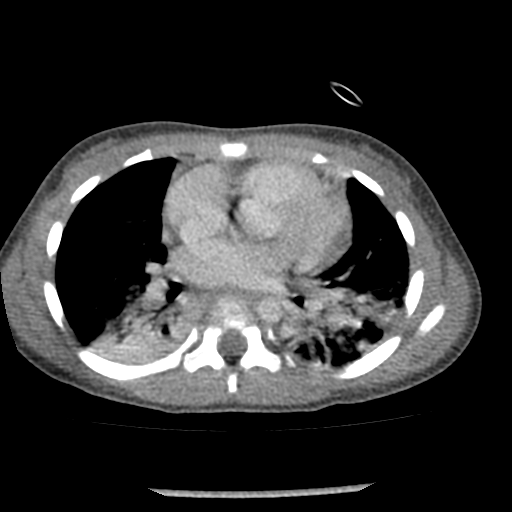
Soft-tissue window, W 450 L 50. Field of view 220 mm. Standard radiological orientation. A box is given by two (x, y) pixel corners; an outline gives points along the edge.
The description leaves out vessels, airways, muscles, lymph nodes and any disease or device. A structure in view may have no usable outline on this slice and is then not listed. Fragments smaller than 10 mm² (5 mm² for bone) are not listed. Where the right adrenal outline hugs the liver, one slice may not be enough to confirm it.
CT, axial slice, female, 3 years old, with intravenous and oral contrast.
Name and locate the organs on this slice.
[{"structure": "right lung", "location": ["outline (160, 158) (175, 160) (160, 213) (160, 242) (165, 253) (158, 260) (148, 258) (145, 261) (147, 281) (131, 285) (124, 295) (120, 312) (107, 317) (102, 330) (84, 342) (71, 327) (56, 287) (56, 259) (64, 229) (79, 203) (97, 186) (134, 164)"]},
{"structure": "heart", "location": ["outline (262, 160) (284, 160) (301, 165) (315, 173) (343, 199) (349, 227) (347, 241) (340, 254) (329, 264) (280, 291) (201, 287) (168, 272) (165, 268) (168, 254) (165, 199) (173, 182) (184, 172) (204, 164)"]},
{"structure": "spinal canal", "location": ["(217, 330)-(246, 356)"]},
{"structure": "left lung", "location": ["outline (351, 179) (376, 196) (394, 219) (405, 242) (408, 273) (398, 305) (391, 300) (378, 298) (369, 290) (361, 291) (346, 285) (346, 273) (333, 277) (323, 275) (352, 244) (353, 217) (347, 196) (347, 184)", "(363, 322)-(381, 340)"]},
{"structure": "bones", "location": ["(44, 282)-(62, 326)", "(46, 222)-(62, 256)", "(70, 176)-(100, 202)", "outline (193, 328) (197, 331) (197, 338) (182, 352) (177, 365) (129, 380) (118, 380) (105, 376) (88, 366) (79, 355) (80, 352) (91, 349) (94, 351) (94, 354) (110, 361) (126, 365) (143, 365) (159, 360) (173, 353) (187, 339)", "(124, 149)-(151, 165)", "outline (210, 326) (218, 327) (222, 331) (218, 336) (216, 349) (222, 358) (224, 364) (219, 369) (215, 369) (210, 365) (204, 365) (190, 372) (184, 367) (184, 357) (186, 354) (191, 353) (201, 344) (203, 340) (203, 334) (206, 329)", "(220, 143)-(246, 156)", "outline (240, 314) (244, 318) (244, 322) (247, 327) (255, 326) (258, 328) (260, 331) (260, 338) (263, 346) (269, 352) (278, 357) (279, 367) (275, 371) (271, 371) (266, 367) (259, 365) (255, 365) (246, 369) (240, 364) (240, 361) (248, 348) (247, 339) (238, 328) (224, 325) (224, 320) (228, 315) (237, 316)", "(227, 374)-(236, 392)", "(286, 355)-(294, 365)", "(314, 156)-(322, 161)", "outline (396, 336) (400, 339) (396, 348) (387, 358) (377, 366) (355, 377) (339, 377) (339, 375) (343, 373) (348, 366) (359, 360) (385, 341)", "(352, 170)-(383, 195)", "(396, 211)-(414, 245)", "(405, 270)-(423, 315)", "(420, 305)-(443, 332)"]},
{"structure": "skin surface", "location": ["outline (149, 121) (220, 127) (325, 124) (362, 132) (391, 147) (425, 181) (475, 271) (481, 307) (477, 326) (466, 347) (441, 372) (403, 391) (370, 401) (297, 413) (179, 414) (156, 411) (87, 393) (40, 370) (20, 350) (1, 305) (4, 300) (0, 272) (1, 240) (46, 175) (72, 147) (98, 132)"]}]